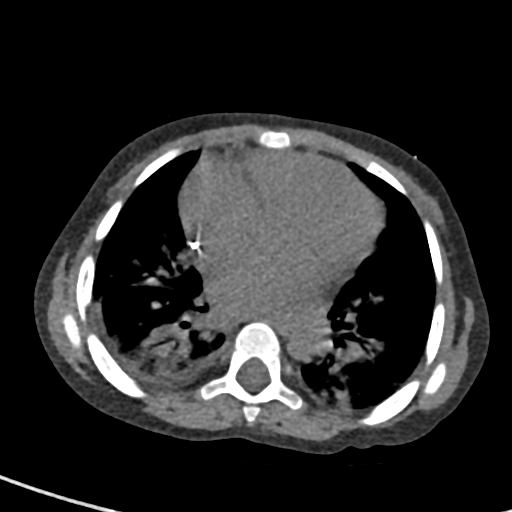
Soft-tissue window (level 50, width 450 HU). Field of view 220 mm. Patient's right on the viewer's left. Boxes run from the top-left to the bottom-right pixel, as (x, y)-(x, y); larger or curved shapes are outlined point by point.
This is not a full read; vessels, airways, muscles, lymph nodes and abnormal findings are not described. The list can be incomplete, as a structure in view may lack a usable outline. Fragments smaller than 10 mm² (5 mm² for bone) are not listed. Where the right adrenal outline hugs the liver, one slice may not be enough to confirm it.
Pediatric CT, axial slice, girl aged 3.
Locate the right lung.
Outline (188, 152) (198, 155) (175, 193) (175, 209) (184, 245) (174, 252) (165, 241) (159, 246) (169, 269) (157, 263) (146, 270) (136, 258) (131, 263) (140, 273) (126, 285) (129, 288) (158, 288) (171, 292) (176, 288) (169, 281) (187, 277) (188, 271) (193, 270) (201, 279) (201, 288) (189, 298) (190, 307) (131, 340) (130, 331) (112, 333) (108, 329) (104, 318) (105, 295) (97, 295) (94, 291) (98, 258) (112, 227) (136, 189) (163, 166) with a hole (168, 298) (170, 303) (162, 310) (150, 312) (146, 309) (151, 299) (163, 302).
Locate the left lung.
At (302, 365)-(325, 384); outline (356, 168) (382, 180) (407, 199) (425, 233) (433, 271) (431, 318) (419, 357) (405, 377) (389, 381) (379, 395) (353, 391) (351, 385) (356, 371) (375, 384) (375, 368) (393, 354) (386, 341) (373, 335) (370, 329) (360, 331) (358, 320) (362, 309) (374, 309) (386, 299) (388, 292) (369, 289) (365, 298) (355, 295) (348, 299) (340, 310) (341, 315) (330, 314) (342, 289) (355, 278) (362, 263) (367, 258) (376, 259) (376, 253) (388, 235) (383, 234) (390, 229) (386, 202) (356, 172).
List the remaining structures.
- Spinal canal: outline (249, 360) (259, 361) (264, 366) (268, 375) (268, 380) (265, 386) (257, 391) (248, 390) (239, 381) (240, 369)
- Heart: outline (222, 148) (284, 150) (336, 160) (346, 165) (382, 202) (384, 218) (379, 232) (351, 275) (334, 291) (322, 318) (314, 321) (287, 317) (233, 321) (210, 303) (180, 216) (179, 194) (201, 155) (208, 150)
- Esophagus: (275, 320)-(295, 337)
- Bones: (64, 315)-(79, 345); outline (88, 257) (90, 257) (93, 262) (93, 279) (91, 285) (90, 298) (84, 306) (83, 319) (80, 315) (78, 308) (76, 287) (81, 265); outline (91, 335) (96, 337) (120, 369) (132, 380) (143, 395) (134, 396) (125, 393) (118, 389) (103, 375) (96, 365) (89, 349) (88, 338); (96, 202)-(120, 239); outline (173, 150) (177, 151) (173, 157) (158, 167) (141, 182) (136, 184) (136, 180) (138, 177) (152, 162) (169, 151); outline (253, 323) (265, 324) (273, 332) (278, 345) (279, 380) (299, 397) (301, 400) (299, 407) (294, 409) (278, 399) (247, 402) (228, 392) (219, 393) (207, 399) (202, 396) (203, 386) (227, 374) (236, 350) (238, 335) (245, 327) with a hole (253, 355) (259, 357) (266, 364) (271, 378) (271, 383) (256, 396) (249, 395) (235, 380) (238, 368); (244, 407)-(259, 421); (260, 132)-(289, 147); outline (415, 381) (418, 382) (417, 389) (408, 403) (401, 410) (391, 417) (378, 423) (369, 424) (363, 421) (368, 418) (380, 404) (406, 385); outline (371, 162) (376, 163) (392, 175) (402, 186) (404, 192) (400, 191) (380, 176) (369, 171) (367, 168); (425, 364)-(445, 393); (426, 223)-(442, 281); outline (440, 304) (444, 309) (442, 334) (437, 351) (433, 359) (428, 363) (428, 338) (432, 325) (434, 311)
- Skin surface: outline (220, 112) (294, 116) (373, 134) (413, 155) (432, 171) (444, 187) (461, 222) (473, 258) (487, 309) (489, 337) (485, 358) (469, 390) (443, 420) (422, 436) (397, 445) (331, 454) (303, 453) (239, 439) (179, 439) (136, 427) (100, 411) (79, 396) (53, 365) (36, 326) (34, 294) (42, 265) (62, 229) (101, 171) (127, 144) (172, 120)